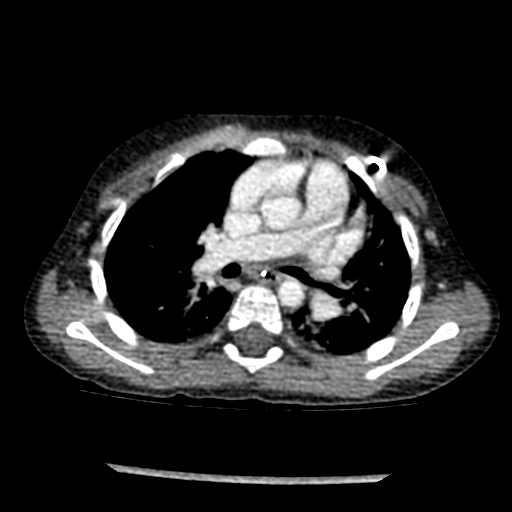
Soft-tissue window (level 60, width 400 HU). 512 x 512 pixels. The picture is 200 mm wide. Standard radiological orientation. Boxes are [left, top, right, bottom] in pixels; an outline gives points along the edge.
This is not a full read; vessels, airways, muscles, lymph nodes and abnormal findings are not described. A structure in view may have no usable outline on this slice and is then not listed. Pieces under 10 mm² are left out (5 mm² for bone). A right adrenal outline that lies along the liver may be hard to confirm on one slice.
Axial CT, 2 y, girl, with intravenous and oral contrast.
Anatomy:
| Label | Position |
|---|---|
| Right lung | outline 226,150 246,156 251,161 233,179 221,220 218,223 209,221 195,239 202,251 189,267 191,285 185,290 186,303 181,311 185,315 195,304 217,290 225,291 231,300 221,318 205,331 185,334 172,341 152,339 128,322 110,295 104,270 108,248 122,220 139,200 191,158 205,152 219,154; [223, 264, 239, 277] |
| Heart | outline 306,156 326,158 340,166 363,202 365,227 353,257 341,268 292,262 245,264 237,261 228,251 223,237 224,214 233,183 260,160 |
| Spinal canal | [236, 323, 270, 354] |
| Esophagus | [255, 266, 278, 284] |
| Left lung | [286, 268, 310, 282]; outline 375,204 389,214 407,253 409,282 405,300 392,325 384,333 373,334 365,345 351,351 335,349 330,339 323,337 330,322 350,318 355,312 366,323 371,322 369,312 353,299 359,293 370,292 371,288 365,280 361,280 358,269 353,275 346,274 345,270 350,261 360,253 365,254 372,243; [327, 286, 343, 296]; [354, 177, 364, 190] |
| Bones | outline 81,320 90,333 100,343 125,358 131,359 132,361 138,364 142,364 149,367 152,371 150,373 143,372 131,365 120,361 93,342 86,339 75,338 69,335 66,331 68,325 72,322; [89, 260, 105, 303]; [102, 200, 125, 246]; [103, 313, 135, 345]; outline 174,154 180,154 183,156 183,162 171,167 164,172 160,176 160,180 157,185 152,187 156,173 161,170 172,159 172,156; [224, 344, 281, 372]; [228, 286, 281, 333]; [244, 138, 284, 154]; outline 350,156 358,160 363,165 367,178 374,183 376,188 375,191 373,191 362,177 352,170 346,163 346,159; outline 446,322 453,322 457,326 458,331 453,337 433,343 411,358 395,365 374,379 369,379 366,377 366,374 370,370 379,366 385,366 390,364 425,343; [368, 338, 394, 361]; [397, 217, 418, 264]; [403, 286, 420, 326] |
| Skin surface | outline 200,112 341,116 374,128 404,148 429,179 459,244 495,299 499,321 487,350 458,377 420,397 337,409 256,401 154,399 126,395 77,379 49,361 28,334 24,304 38,267 92,173 121,142 149,124 180,114 |